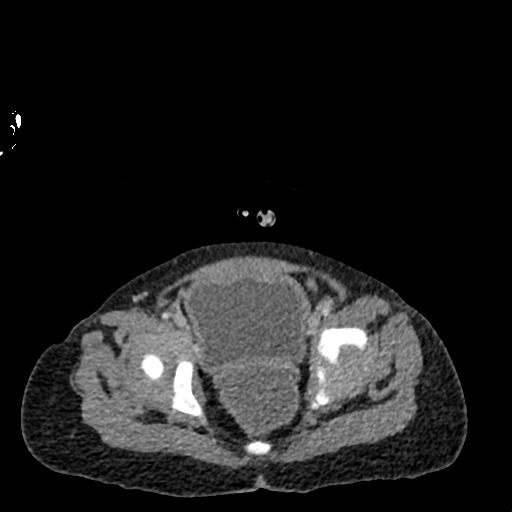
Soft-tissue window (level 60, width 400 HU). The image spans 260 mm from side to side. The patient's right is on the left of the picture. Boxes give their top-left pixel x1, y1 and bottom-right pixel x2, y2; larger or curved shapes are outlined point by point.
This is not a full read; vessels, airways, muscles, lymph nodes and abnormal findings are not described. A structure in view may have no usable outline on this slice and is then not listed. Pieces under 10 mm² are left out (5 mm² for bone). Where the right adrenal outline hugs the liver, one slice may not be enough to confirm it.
Axial CT, male aged 3, contrast given.
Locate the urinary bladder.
Outline [241, 275, 261, 280, 292, 276, 297, 280, 309, 302, 304, 321, 304, 355, 298, 362, 244, 360, 207, 375, 184, 308, 186, 290, 199, 279, 224, 281]; about 25.6 cm² on this slice.
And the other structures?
Rectum: outline [248, 362, 272, 364, 294, 370, 302, 385, 299, 409, 293, 420, 260, 438, 248, 436, 239, 427, 222, 406, 213, 388, 213, 380, 218, 374]; about 13.1 cm² on this slice
Right femoral head: outline [146, 353, 155, 354, 160, 359, 163, 365, 162, 373, 155, 379, 149, 377, 142, 368, 142, 358]; about 1.2 cm² on this slice
Other bones: outline [182, 361, 189, 362, 192, 367, 190, 384, 191, 393, 200, 408, 201, 412, 199, 415, 194, 415, 181, 411, 172, 406, 174, 402, 173, 398, 175, 395, 174, 378, 176, 375, 178, 365]; x1=248 y1=442 x2=269 y2=453; x1=312 y1=391 x2=327 y2=407; outline [331, 328, 357, 328, 364, 333, 366, 338, 365, 343, 362, 347, 359, 347, 352, 343, 340, 345, 338, 348, 335, 361, 331, 362, 321, 353, 318, 348, 322, 333, 325, 330]
Outer skin contour: outline [261, 237, 310, 248, 345, 262, 386, 284, 426, 318, 451, 357, 465, 399, 465, 439, 451, 463, 417, 477, 363, 481, 306, 492, 263, 490, 177, 497, 68, 475, 50, 469, 33, 456, 22, 434, 21, 404, 30, 373, 48, 347, 119, 287, 166, 260, 207, 244]